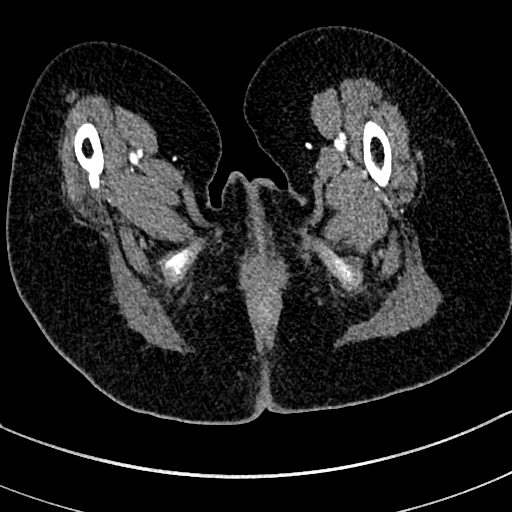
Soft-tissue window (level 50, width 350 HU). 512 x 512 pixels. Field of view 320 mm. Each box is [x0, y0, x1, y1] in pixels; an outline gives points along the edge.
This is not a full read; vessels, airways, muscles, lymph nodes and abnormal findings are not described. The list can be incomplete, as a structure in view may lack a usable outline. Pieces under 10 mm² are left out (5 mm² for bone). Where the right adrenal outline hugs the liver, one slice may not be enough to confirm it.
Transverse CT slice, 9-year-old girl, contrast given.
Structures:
| Label | Position |
|---|---|
| Right proximal femur | [74, 122, 104, 189] |
| Left proximal femur | [363, 121, 391, 186] |
| Other bones | [167, 251, 186, 273] |
| Skin surface | outline 327,25 360,28 391,40 427,68 463,110 510,209 510,318 478,355 454,371 421,387 367,403 300,413 269,412 245,424 229,427 159,419 120,405 94,386 51,345 20,298 10,272 6,247 10,170 20,122 34,84 59,53 75,44 100,40 129,46 172,71 211,114 221,142 218,184 232,174 275,179 279,175 278,170 257,142 244,114 248,84 262,61 282,42 305,30 |